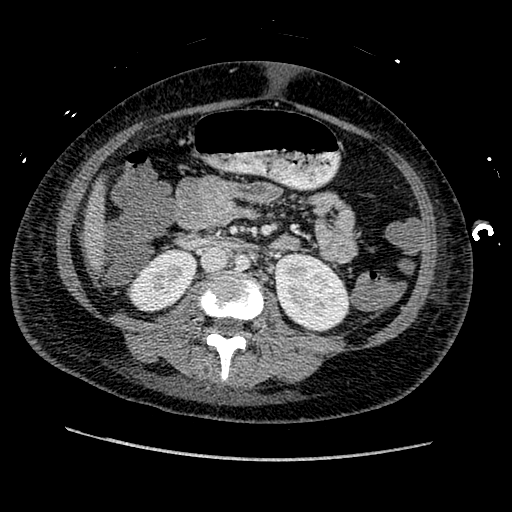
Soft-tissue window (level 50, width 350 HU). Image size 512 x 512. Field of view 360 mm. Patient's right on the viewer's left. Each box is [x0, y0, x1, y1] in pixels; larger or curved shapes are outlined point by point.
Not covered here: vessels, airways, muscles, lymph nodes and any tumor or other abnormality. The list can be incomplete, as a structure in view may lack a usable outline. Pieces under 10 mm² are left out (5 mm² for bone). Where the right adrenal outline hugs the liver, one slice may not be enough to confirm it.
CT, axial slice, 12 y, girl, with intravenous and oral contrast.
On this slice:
Liver at [83, 170, 105, 275]; 8.8 cm². Large intestine: outline 140,148 151,154 157,174 169,183 175,214 170,226 157,240 154,255 130,280 108,287 103,283 106,275 107,226 119,212 112,194 128,154; outline 405,217 417,217 422,228 422,244 409,281 401,294 385,307 372,311 360,309 352,302 352,288 359,275 365,270 390,270 394,266 399,253 390,245 386,226 389,222; 48.3 cm². Right kidney: outline 169,249 184,250 194,257 197,265 191,282 173,304 163,309 149,312 136,307 128,295 131,283 155,257; 14.6 cm². Small intestine: outline 209,175 244,184 266,182 282,188 284,192 270,205 265,205 261,209 261,215 255,219 237,218 225,227 187,230 175,221 176,185 186,176 203,178; [269, 235, 300, 250]; outline 323,190 331,190 337,193 355,211 355,236 358,252 349,263 326,261 319,255 315,217 306,199 308,196; 37.1 cm². Duodenum: [177, 233, 261, 252]; 5.0 cm². Stomach: outline 232,109 286,110 323,123 334,133 340,145 340,162 335,176 317,189 299,191 264,176 230,174 207,166 194,149 195,124 207,114; 46.6 cm². The left kidney is at outline 296,253 311,256 326,265 339,278 347,292 347,312 339,323 329,329 313,330 304,327 292,319 280,303 276,288 276,265 284,256; 21.3 cm². Bones: outline 244,281 249,281 255,284 262,296 263,306 260,312 252,318 240,319 232,316 211,315 207,313 201,305 201,298 208,290 215,296 215,303 220,308 225,305 225,302 235,302 242,298 243,295 246,297 249,293 244,289 248,286; outline 211,333 216,333 226,339 239,335 246,341 245,347 243,349 236,348 233,351 230,358 227,377 225,379 221,375 222,365 220,355 215,346 209,345 207,343 206,339. Skin surface: outline 238,60 266,60 311,68 346,82 380,102 410,129 429,152 473,231 473,280 461,327 433,371 411,392 390,405 366,413 310,423 229,423 175,415 126,401 62,371 30,346 18,326 10,294 12,249 26,207 55,160 92,123 139,90 186,70.